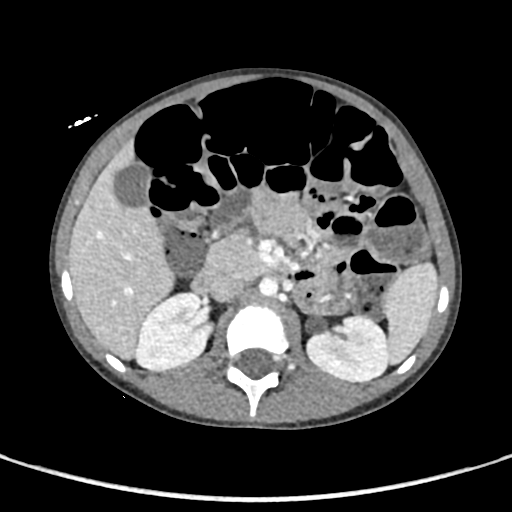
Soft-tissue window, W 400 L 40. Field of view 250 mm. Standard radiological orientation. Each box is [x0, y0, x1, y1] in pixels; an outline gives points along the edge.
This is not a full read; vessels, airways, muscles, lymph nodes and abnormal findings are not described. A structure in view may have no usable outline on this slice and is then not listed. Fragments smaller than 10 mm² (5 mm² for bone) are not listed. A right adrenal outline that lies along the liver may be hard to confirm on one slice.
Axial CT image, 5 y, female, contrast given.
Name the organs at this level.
Liver, gallbladder, large intestine, right kidney, duodenum, pancreas, small intestine, spinal canal, left kidney and spleen.
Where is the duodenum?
Outline 206,266 210,266 219,271 221,273 221,276 215,280 209,289 201,293 198,293 194,291 190,285 199,272; [267, 267, 292, 281]; about 2.0 cm² on this slice.
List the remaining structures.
Liver: outline 128,141 132,145 132,159 111,173 111,194 120,206 146,210 153,218 173,284 169,293 144,316 133,354 125,359 114,354 96,337 78,309 71,280 70,246 90,190; about 29.7 cm² on this slice
Gallbladder: [112, 162, 149, 207]; about 3.4 cm² on this slice
Large intestine: outline 264,76 303,80 331,92 340,102 372,115 388,132 404,173 403,181 381,196 362,191 336,192 317,184 303,166 272,165 265,170 258,186 250,189 238,187 222,197 209,231 203,265 193,277 181,278 166,261 160,227 149,208 151,171 134,152 136,130 147,117 165,106 191,104 212,90; [349, 248, 399, 321]; about 71.8 cm² on this slice
Right kidney: outline 183,293 197,296 200,302 198,308 185,320 185,324 192,330 204,323 213,325 203,349 192,359 174,367 149,369 140,365 136,359 136,351 146,317 164,300; about 9.5 cm² on this slice
Pancreas: [206, 234, 266, 279]; about 4.3 cm² on this slice
Small intestine: outline 278,166 305,169 315,185 334,192 347,203 354,202 359,194 377,199 393,193 408,195 427,232 431,255 422,261 405,264 381,259 368,248 358,247 347,257 350,288 344,296 348,310 327,316 305,313 292,296 294,273 304,259 310,256 319,258 331,250 334,246 330,242 300,232 298,244 292,247 274,237 253,238 239,232 220,234 215,230 216,216 223,199 237,189 252,191 259,188 268,169; about 36.5 cm² on this slice
Spinal canal: [239, 348, 271, 378]
Left kidney: outline 352,316 372,321 381,329 386,338 386,365 379,375 366,381 352,382 336,377 314,363 306,352 307,341 319,334 332,334 346,341 343,320; about 9.0 cm² on this slice
Spleen: outline 426,262 431,263 437,273 437,289 431,315 423,333 407,356 398,363 390,364 389,323 384,308 386,294 404,270; about 8.9 cm² on this slice
Skeleton: [61, 271, 72, 299]; [106, 354, 125, 371]; [227, 306, 287, 355]; outline 230,367 238,369 244,375 252,380 259,380 272,372 275,372 277,374 278,383 273,387 268,387 260,395 255,408 255,414 252,416 250,415 250,401 246,392 239,385 228,379 227,374; [398, 356, 414, 373]; [438, 287, 448, 311]
Outer skin contour: outline 235,70 319,76 347,84 379,102 396,117 417,145 441,190 453,222 461,259 461,294 449,339 430,368 405,393 371,413 344,423 308,429 249,429 202,425 166,415 129,396 99,375 74,346 54,303 49,271 52,228 64,190 87,150 113,123 160,94 203,76